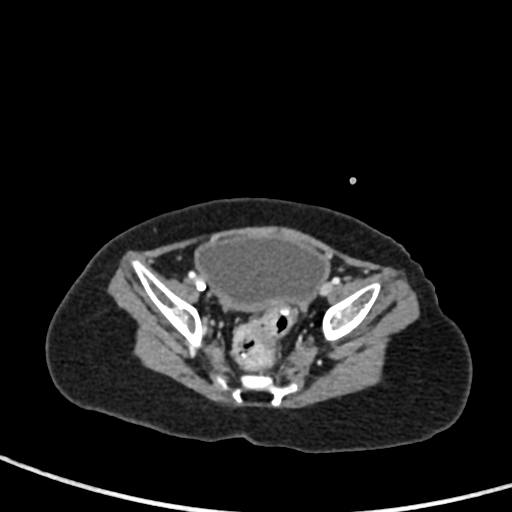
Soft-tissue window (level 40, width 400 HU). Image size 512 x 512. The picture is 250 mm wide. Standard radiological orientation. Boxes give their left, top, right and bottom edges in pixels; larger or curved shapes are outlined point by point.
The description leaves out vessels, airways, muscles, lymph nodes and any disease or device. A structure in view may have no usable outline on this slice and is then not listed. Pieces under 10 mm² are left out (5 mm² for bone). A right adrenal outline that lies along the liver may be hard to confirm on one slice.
Axial CT, 3 y, male, contrast given.
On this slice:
| Structure | Location |
|---|---|
| Large intestine | outline (282, 307) (291, 307) (294, 310) (297, 318) (287, 333) (279, 340) (265, 324) (250, 319) (250, 317) (256, 313) (268, 312); about 2.1 cm² on this slice |
| Urinary bladder | outline (260, 234) (294, 240) (327, 259) (327, 278) (308, 304) (282, 305) (260, 311) (233, 309) (219, 299) (198, 272) (195, 255) (201, 245) (223, 238); about 19.3 cm² on this slice |
| Rectum | left=232, top=322, right=276, bottom=372; about 4.4 cm² on this slice |
| Skeleton | outline (135, 261) (142, 265) (173, 294) (196, 310) (202, 327) (202, 334) (199, 345) (193, 348) (192, 353) (191, 344) (186, 337) (162, 313) (147, 293) (134, 267) (133, 262); left=218, top=378, right=225, bottom=387; left=233, top=390, right=241, bottom=401; left=242, top=376, right=271, bottom=387; left=270, top=384, right=296, bottom=405; outline (376, 283) (379, 285) (379, 290) (363, 319) (344, 335) (334, 340) (327, 339) (323, 330) (323, 319) (326, 312) (332, 306) (361, 289) |
| Outer skin contour | outline (229, 197) (269, 197) (330, 208) (361, 220) (399, 243) (423, 270) (442, 307) (467, 342) (472, 378) (467, 401) (458, 418) (438, 434) (409, 445) (309, 454) (240, 440) (204, 442) (173, 437) (82, 408) (62, 395) (48, 370) (46, 335) (57, 307) (91, 258) (115, 236) (149, 218) (192, 204) |